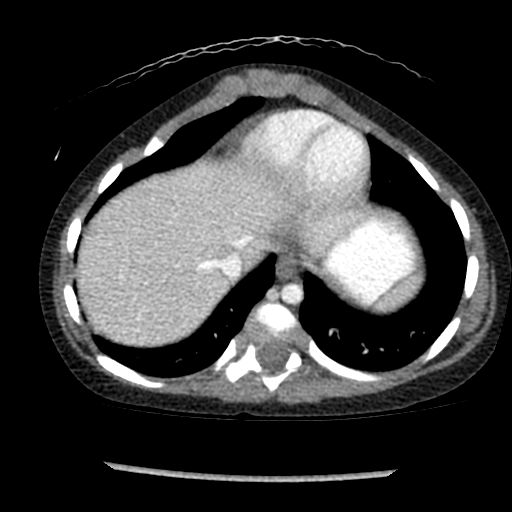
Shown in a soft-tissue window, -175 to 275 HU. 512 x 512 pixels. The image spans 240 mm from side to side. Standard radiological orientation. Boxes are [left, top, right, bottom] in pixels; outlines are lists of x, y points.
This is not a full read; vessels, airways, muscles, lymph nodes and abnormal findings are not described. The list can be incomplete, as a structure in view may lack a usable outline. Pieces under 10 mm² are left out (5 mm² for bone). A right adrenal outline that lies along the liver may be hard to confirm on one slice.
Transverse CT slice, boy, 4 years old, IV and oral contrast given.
Outlined structures:
Liver at outline 229,156 248,161 268,179 281,199 281,216 267,252 217,299 196,327 179,339 163,345 139,346 115,341 98,332 86,315 78,283 80,251 95,215 134,184. The right lung is at outline 271,258 271,284 249,308 241,326 230,337 223,350 198,369 175,375 156,375 132,367 101,348 99,343 103,341 114,347 145,352 167,349 186,342 205,326 239,284; outline 245,98 258,98 261,100 261,104 228,127 197,156 183,163 142,175 109,196 105,196 108,189 125,170 161,150 181,128. Heart at outline 292,109 327,112 357,130 365,139 367,180 351,200 328,207 290,203 270,175 249,157 248,138 257,124 269,114. The spinal canal is at [259, 344, 287, 370]. Esophagus: [276, 256, 298, 281]. The left lung is at outline 370,136 406,160 450,209 461,233 466,258 461,294 447,324 419,355 399,367 386,370 353,367 330,357 303,327 299,317 305,295 304,280 308,274 317,278 347,306 374,317 387,317 401,311 419,296 426,284 427,274 422,269 424,248 414,225 400,210 371,196. The stomach is at outline 373,216 392,216 401,220 413,236 415,258 408,270 381,294 356,302 348,296 325,263 336,243 357,224. Spleen at outline 418,270 423,272 423,279 415,292 403,304 388,312 372,312 369,310 395,284. Bones: [64, 285, 79, 322]; [66, 218, 80, 252]; [98, 163, 122, 192]; outline 98,356 108,357 135,372 144,379 150,382 158,382 161,385 159,387 150,387 132,382 116,375 101,365 98,361; [144, 137, 162, 155]; [216, 340, 235, 369]; outline 250,345 252,345 255,349 255,358 261,368 260,371 248,370 246,373 236,380 231,381 226,375 226,368 232,362 237,362 240,360 246,353; [257, 303, 295, 335]; outline 292,353 296,353 298,355 301,361 300,364 295,370 291,371 273,390 270,390 264,383 262,377 275,377 286,372 286,363; outline 310,341 312,341 325,356 337,364 363,374 370,375 376,379 357,380 333,372 319,363 310,354; outline 410,156 420,162 426,168 437,183 438,189 433,188 418,172 411,162 409,158; outline 456,318 459,319 459,323 450,339 434,356 427,359 426,358 430,349 435,341 448,325; [451, 199, 469, 238]; [465, 256, 478, 297]. Skin surface: outline 249,62 308,66 350,84 441,148 470,177 486,200 510,243 510,301 489,356 470,378 453,390 416,405 366,417 315,421 268,420 243,415 201,417 102,397 82,384 64,362 46,326 38,285 42,245 63,195 88,162 134,121 194,82 223,68.